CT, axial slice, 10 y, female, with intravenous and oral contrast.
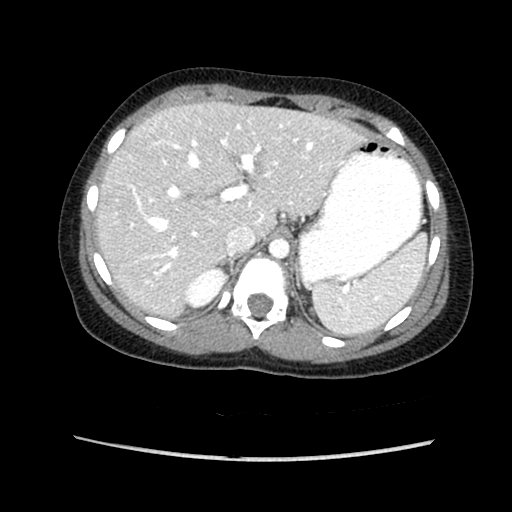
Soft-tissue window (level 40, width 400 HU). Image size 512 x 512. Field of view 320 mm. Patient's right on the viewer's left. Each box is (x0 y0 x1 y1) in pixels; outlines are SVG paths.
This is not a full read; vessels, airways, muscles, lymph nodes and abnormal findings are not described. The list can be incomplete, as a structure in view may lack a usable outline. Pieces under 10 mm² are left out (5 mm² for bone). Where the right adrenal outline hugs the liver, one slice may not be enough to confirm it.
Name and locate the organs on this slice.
[{"structure": "vertebral canal", "location": ["(248 293 272 316)"]},
{"structure": "liver", "location": ["outline M203 102L317 114L354 130L363 139L338 163L314 209L300 216L278 210L272 229L255 243L198 272L185 289L181 311L172 318H165L138 306L121 288L106 261L98 238L101 189L116 152L138 126L164 110Z"], "area": "area 134.8 cm²"},
{"structure": "spleen", "location": ["outline M423 232L426 234L425 264L413 292L397 312L379 325L356 334H339L322 323L313 304L312 290L316 284H353Z"], "area": "area 22.8 cm²"},
{"structure": "stomach", "location": ["outline M367 140L382 142L395 149L417 174L422 191L419 227L397 251L366 273L346 281L321 280L308 287L300 279L298 236L318 215L340 164Z"], "area": "area 47.4 cm²"},
{"structure": "right adrenal", "location": ["outline M235 254H239L240 256L236 257L233 260L232 273L230 274L229 261L222 266L219 264L223 259L229 258Z"]},
{"structure": "left adrenal", "location": ["(295 257 300 288)"]},
{"structure": "right kidney", "location": ["(186 268 225 308)"], "area": "area 4.1 cm²"},
{"structure": "bone", "location": ["(87 185 98 210)", "outline M96 253L99 254L102 258L108 270L111 281V283L109 284L102 278L95 266L94 254Z", "(107 129 124 152)", "(146 317 176 330)", "(218 291 230 307)", "outline M254 258H266L280 267L284 279L283 292L287 298L285 317L264 328L257 338H254L252 331L242 318L235 315L232 311L234 288L247 263Z with a hole M257 291H263L273 299L272 308L262 319L245 318L244 316L248 314L246 299L251 293Z", "(322 336 344 347)", "outline M406 307L410 308V311L407 316L400 323L392 328L385 329L386 324L390 319Z", "(387 127 403 144)", "(426 181 439 208)", "(428 236 440 264)"]},
{"structure": "body surface (skin)", "location": ["outline M202 66L287 76H323L356 82L395 100L423 127L445 161L459 192L469 225L473 256V284L467 315L457 334L442 349L413 365L380 375L310 379L248 369H188L154 363L121 353L85 329L76 314L58 251L60 213L72 175L94 136L131 94L168 72Z"]}]